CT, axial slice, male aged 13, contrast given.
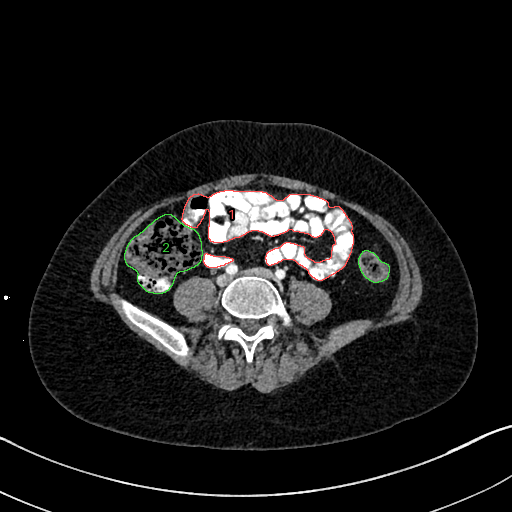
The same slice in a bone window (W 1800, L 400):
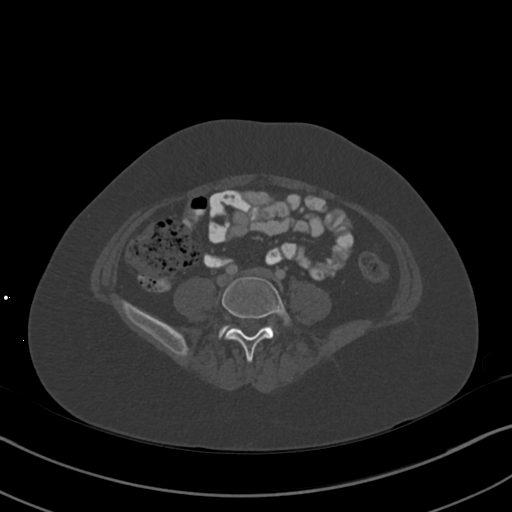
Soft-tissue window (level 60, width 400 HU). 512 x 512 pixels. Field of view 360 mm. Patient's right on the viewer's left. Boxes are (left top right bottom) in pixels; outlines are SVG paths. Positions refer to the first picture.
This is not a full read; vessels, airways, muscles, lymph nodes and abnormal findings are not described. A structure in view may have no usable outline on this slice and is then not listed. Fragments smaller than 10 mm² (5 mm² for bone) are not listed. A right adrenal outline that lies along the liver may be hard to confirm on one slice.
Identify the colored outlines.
1: small intestine
2: large intestine
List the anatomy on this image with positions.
Small intestine: outline M224 190L262 191L277 200L289 194H310L326 200L330 207L339 206L351 222L353 234L351 252L345 265L328 277L317 280L292 259L271 265L266 263V253L285 242L303 246L305 255L315 262L328 259L335 241L327 229L317 237L291 229L274 236L252 230L227 241L213 242L208 238L207 209L197 227L182 221L183 209L190 196L198 193L208 197Z; (203 253 233 267); 41.7 cm²
Large intestine: outline M164 214H171L198 233L202 255L197 265L176 274L168 290L153 293L146 291L138 283V274L126 264L124 253L134 236Z; (358 250 389 282); 24.0 cm²
Bones: outline M123 302H126L163 322L178 332L183 337L185 345L187 347V352L185 355L175 353L150 333L134 323L126 314L123 307Z; outline M226 325L240 329L247 336L255 335L261 328L269 325L273 330V336L271 338L261 339L254 348L251 361H248L246 358L244 348L237 340L227 339L223 335L221 337L218 336L220 330Z; (222 276 289 323)
Skin surface: outline M218 120L297 122L319 126L380 159L418 194L449 237L461 260L477 316V347L473 365L463 385L448 401L426 415L347 443L309 449L236 451L158 445L116 435L81 420L49 393L32 360L28 323L36 290L60 240L79 214L141 155L181 130Z